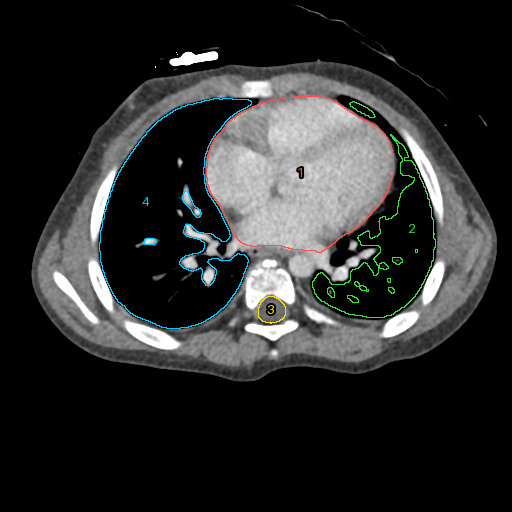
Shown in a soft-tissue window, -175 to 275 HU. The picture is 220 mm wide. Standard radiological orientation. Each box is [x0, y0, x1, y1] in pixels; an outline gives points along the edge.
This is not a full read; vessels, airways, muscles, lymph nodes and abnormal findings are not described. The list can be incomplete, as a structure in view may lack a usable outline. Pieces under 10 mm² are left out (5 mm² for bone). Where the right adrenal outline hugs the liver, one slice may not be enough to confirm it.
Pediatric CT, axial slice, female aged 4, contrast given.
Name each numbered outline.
1: heart
2: left lung
3: spinal canal
4: right lung
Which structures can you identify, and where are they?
Spinal canal: [258, 296, 285, 323]
Right lung: outline 213,98 251,101 224,123 211,140 204,158 205,187 230,236 221,241 186,224 183,232 203,241 204,248 186,255 179,263 192,271 200,267 201,278 209,285 216,270 207,262 208,259 229,260 239,253 244,254 248,262 235,293 216,314 188,327 161,327 133,315 113,295 100,262 102,219 118,172 146,132 173,110 with a hole 186,190 193,205 200,210 198,217 182,199
Left lung: outline 390,134 404,146 408,155 404,159 413,162 425,187 433,219 433,260 415,296 393,314 384,317 348,314 321,301 314,293 312,281 322,272 332,284 343,284 350,279 350,271 363,262 374,275 378,272 373,258 380,248 361,245 357,237 367,230 371,238 380,232 379,218 385,216 387,219 397,212 400,193 414,179 400,173 402,159; [349, 101, 375, 117]
Heart: outline 293,96 320,96 337,102 376,125 389,140 393,153 393,174 382,201 356,228 321,252 280,245 251,246 240,242 207,184 210,146 227,122 262,102
Esophagus: [248, 247, 277, 258]
Nipple region of the right breast: [127, 95, 135, 108]
Skeleton: outline 55,272 60,273 69,282 84,305 95,316 97,322 94,323 89,320 78,305 59,287 54,279; outline 91,260 94,260 97,263 101,271 111,296 111,310 109,310 102,303 92,285 88,268 88,264; outline 112,170 115,171 114,176 105,201 99,227 96,236 93,240 90,230 91,213 93,205 100,186; outline 127,321 159,330 168,335 179,344 174,348 164,349 143,342 127,330 125,326 125,323; [244, 82, 270, 96]; outline 287,321 295,322 297,326 291,331 282,334 276,339 270,339 264,335 250,332 245,328 248,324 272,326 280,325; [246, 259, 294, 308]; [307, 309, 332, 323]; [382, 312, 418, 336]; outline 405,133 411,137 423,152 435,174 442,199 441,218 434,206 424,178 406,139; [422, 262, 443, 304]
Outer skin contour: outline 316,60 363,68 402,90 441,133 479,193 493,223 497,247 485,292 465,322 432,349 369,371 344,373 293,367 243,381 112,361 73,343 42,308 32,283 32,262 48,217 104,121 139,86 157,76 169,77 230,64 265,67